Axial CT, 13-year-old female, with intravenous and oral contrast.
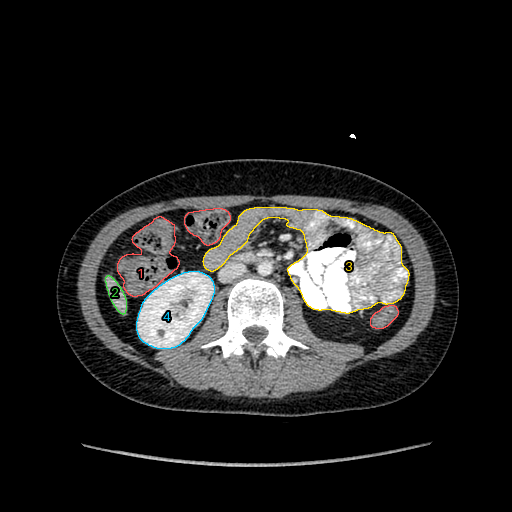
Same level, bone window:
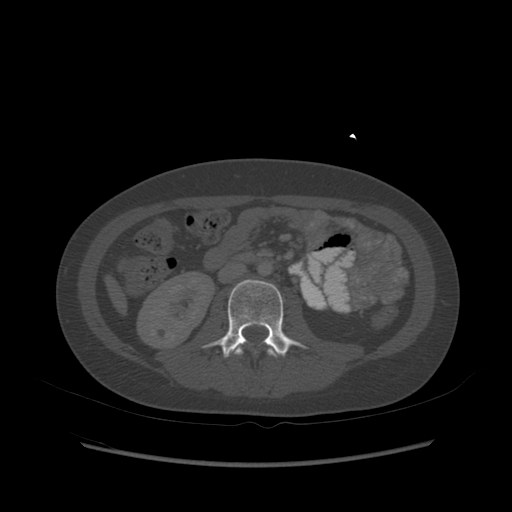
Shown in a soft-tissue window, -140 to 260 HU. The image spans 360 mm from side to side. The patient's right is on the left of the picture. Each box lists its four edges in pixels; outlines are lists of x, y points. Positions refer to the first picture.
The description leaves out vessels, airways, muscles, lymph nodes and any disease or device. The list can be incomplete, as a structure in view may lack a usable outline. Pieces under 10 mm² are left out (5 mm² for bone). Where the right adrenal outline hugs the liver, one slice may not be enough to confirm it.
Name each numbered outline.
1: large intestine
2: liver
3: small intestine
4: right kidney
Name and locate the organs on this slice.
Liver at outline (107, 275) (111, 276) (123, 291) (126, 299) (126, 310) (123, 314) (116, 309) (110, 299) (105, 282) (105, 277). Large intestine: outline (158, 216) (174, 224) (175, 242) (169, 252) (177, 257) (179, 264) (152, 289) (142, 295) (132, 296) (123, 287) (124, 281) (117, 271) (117, 263) (126, 254) (141, 253) (141, 250) (132, 242) (132, 236); outline (213, 208) (222, 208) (228, 211) (230, 215) (230, 220) (221, 230) (219, 239) (212, 244) (206, 245) (197, 236) (193, 235) (187, 230) (184, 224) (184, 217) (188, 212); outline (388, 305) (396, 306) (398, 310) (397, 316) (387, 326) (383, 328) (372, 327) (370, 325) (370, 318) (372, 315) (382, 307). Right kidney: outline (188, 271) (202, 272) (213, 281) (214, 293) (202, 319) (185, 340) (175, 347) (156, 348) (148, 345) (139, 338) (136, 330) (142, 302) (159, 285). The small intestine is at outline (254, 207) (317, 209) (331, 216) (351, 218) (380, 232) (393, 233) (401, 246) (401, 262) (409, 273) (403, 295) (393, 303) (378, 302) (349, 313) (311, 308) (287, 271) (307, 251) (304, 235) (299, 229) (287, 226) (286, 219) (278, 217) (263, 219) (247, 241) (221, 266) (213, 271) (206, 269) (202, 261) (205, 253) (220, 243) (244, 210). The duodenum is at outline (248, 251) (253, 252) (257, 256) (257, 259) (251, 262) (230, 259) (232, 256) (236, 254). Bones: outline (249, 278) (271, 283) (277, 288) (284, 300) (281, 329) (288, 337) (304, 345) (304, 348) (291, 345) (284, 355) (279, 354) (276, 357) (269, 355) (267, 352) (269, 346) (263, 342) (268, 331) (264, 326) (257, 324) (246, 326) (242, 330) (246, 341) (241, 345) (242, 353) (240, 354) (231, 352) (224, 357) (222, 347) (218, 344) (202, 347) (225, 335) (228, 330) (229, 293) (238, 283). Skin surface at outline (244, 158) (315, 162) (366, 174) (411, 198) (437, 224) (451, 251) (457, 274) (457, 319) (442, 360) (415, 391) (379, 407) (296, 417) (174, 411) (144, 405) (116, 393) (98, 381) (77, 358) (60, 323) (56, 284) (63, 254) (78, 227) (104, 203) (149, 178) (194, 164).